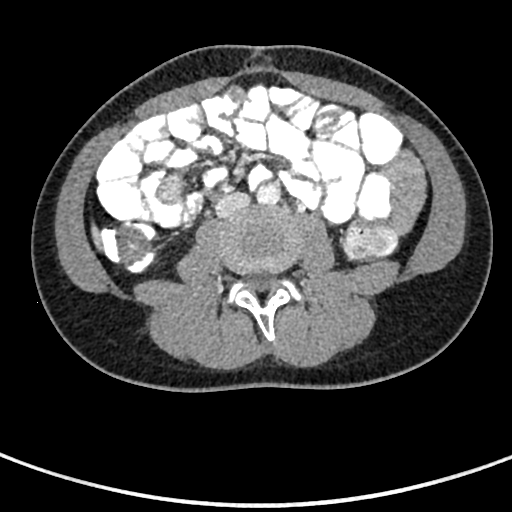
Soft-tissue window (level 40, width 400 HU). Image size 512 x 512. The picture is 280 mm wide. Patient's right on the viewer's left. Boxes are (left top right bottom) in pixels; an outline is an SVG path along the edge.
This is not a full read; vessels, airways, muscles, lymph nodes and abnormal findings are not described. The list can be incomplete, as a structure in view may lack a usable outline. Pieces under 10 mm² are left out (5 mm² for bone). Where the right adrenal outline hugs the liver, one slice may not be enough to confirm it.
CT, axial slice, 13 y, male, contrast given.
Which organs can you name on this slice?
Liver, small intestine and large intestine.
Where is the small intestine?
Outline M235 83L246 89L262 83L293 88L326 102L346 106L359 114L374 112L389 119L403 133V146L417 153L427 174L426 202L409 233L401 238L388 219H369L358 214L341 225L332 226L319 213L288 193L274 178L262 182L250 192L237 188L214 202L207 199L193 221L182 229L169 230L140 219L110 216L96 195L95 173L113 144L140 120L218 94Z.
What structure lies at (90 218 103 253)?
Liver.
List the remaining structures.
- Large intestine: outline M127 221L147 224L156 232L158 256L153 264L139 272L128 271L123 264L112 262L105 253L101 232L102 226L109 223Z; outline M358 217L368 221L388 222L399 240V246L396 252L390 256L376 259L363 261L348 260L344 254L341 240L347 226L352 220Z
- Bones: outline M238 283L242 284L238 291L240 292L245 290L249 292L255 298L261 308H264L268 304L269 300L275 295L279 289L286 291L290 297L285 303L279 305L274 312V338L272 340H269L266 337L257 319L250 310L238 305L234 299L231 301L229 300L232 287Z; (283 281 300 299)
- Skin surface: outline M218 44H299L344 54L382 72L412 92L459 141L485 190L493 228V251L487 282L476 309L459 334L438 355L406 373L358 387L290 389L258 386L186 393L144 387L108 375L85 361L56 330L40 299L30 255L36 204L54 163L78 129L127 84L175 56Z